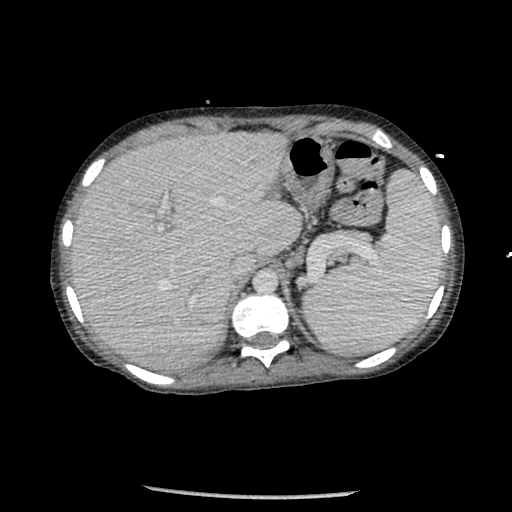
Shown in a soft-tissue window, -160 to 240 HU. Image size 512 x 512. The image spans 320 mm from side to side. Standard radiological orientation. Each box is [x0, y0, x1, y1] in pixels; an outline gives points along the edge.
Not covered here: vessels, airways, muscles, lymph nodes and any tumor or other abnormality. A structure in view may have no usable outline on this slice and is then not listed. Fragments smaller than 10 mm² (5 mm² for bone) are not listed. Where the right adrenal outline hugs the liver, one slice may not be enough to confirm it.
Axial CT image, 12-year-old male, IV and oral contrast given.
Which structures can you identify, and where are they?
Liver: outline 230,133 271,133 286,137 266,197 298,209 303,217 301,230 289,245 270,256 240,253 229,261 228,268 234,277 223,328 217,347 204,362 178,370 140,367 109,347 91,327 80,308 71,267 71,245 78,212 93,182 116,157 171,138. The spinal canal is at [253, 331, 275, 347]. Stomach: outline 303,133 315,134 324,140 330,147 334,158 334,169 329,190 322,202 312,210 288,185 282,172 284,154 288,144 295,136. Spleen at outline 398,169 409,170 418,176 437,216 441,239 441,270 437,288 422,317 397,341 382,349 356,355 330,353 320,345 307,325 301,312 300,297 324,276 347,262 358,257 375,258 378,241 386,225 387,181. Pancreas at [327, 252, 349, 266]; [338, 229, 372, 240]. The large intestine is at outline 347,137 360,140 382,151 386,156 383,172 383,212 381,220 374,225 335,223 328,214 330,207 340,195 336,186 339,178 336,146. The skeleton is at [62, 221, 73, 245]; outline 68,287 70,287 75,294 77,303 81,311 82,321 78,319 70,305 66,293; outline 99,160 103,160 101,169 87,185 84,185 83,179 87,170 92,164; outline 128,364 158,375 165,376 170,378 172,381 166,384 158,384 146,381 132,373 126,366; [233, 294, 287, 337]; outline 281,341 286,341 289,344 288,348 274,355 268,366 266,366 256,356 243,356 241,353 242,349 247,346 254,349 266,350 275,347; outline 391,348 395,350 394,352 384,361 369,367 359,367 357,365 363,360; [373, 130, 390, 147]; [420, 168, 436, 193]; [427, 286, 443, 317]; [441, 226, 450, 252]. The outer skin contour is at outline 296,104 339,104 373,112 398,127 436,163 455,201 464,245 459,296 440,337 403,366 376,377 202,395 150,391 91,361 70,337 50,282 50,253 56,215 68,185 83,162 118,128 155,112 197,106.